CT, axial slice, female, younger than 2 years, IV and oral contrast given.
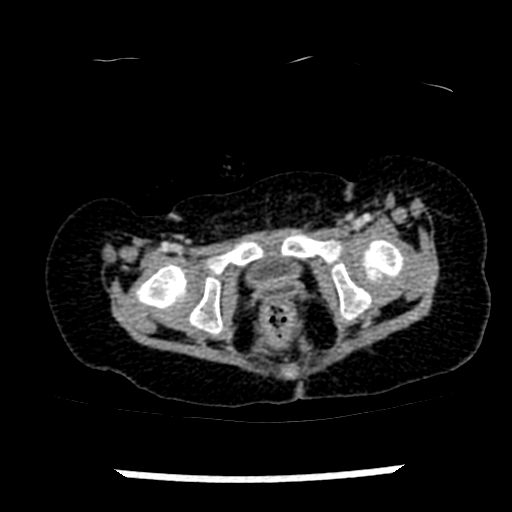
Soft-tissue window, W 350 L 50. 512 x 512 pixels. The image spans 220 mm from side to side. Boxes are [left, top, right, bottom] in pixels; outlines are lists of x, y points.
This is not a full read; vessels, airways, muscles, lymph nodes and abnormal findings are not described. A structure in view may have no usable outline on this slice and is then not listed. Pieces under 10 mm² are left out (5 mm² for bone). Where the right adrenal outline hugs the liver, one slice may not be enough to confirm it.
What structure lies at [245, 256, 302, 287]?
Urinary bladder.
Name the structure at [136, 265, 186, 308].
Right proximal femur.
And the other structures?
Rectum: [258, 298, 301, 352]
Uterus and cervix: [253, 280, 301, 298]
Left proximal femur: [361, 239, 402, 282]
Other bones: [190, 278, 221, 333]; outline 250,242 254,243 261,250 261,256 252,259 244,264 237,264 230,261 223,267 219,273 217,273 210,266 214,263 220,262 221,256 231,252 243,243; [282, 236, 340, 261]; outline 335,264 342,264 349,279 354,285 362,289 370,297 370,301 367,306 349,319 341,311 340,294 336,282 330,273 330,269
Outer skin contour: outline 391,155 420,158 452,173 471,194 481,219 481,276 487,298 485,316 473,349 448,369 372,393 336,393 304,399 221,405 155,393 118,369 83,361 66,340 48,297 46,268 50,248 60,228 83,205 97,199 116,199 127,204 139,216 159,217 188,198 237,192 278,174 327,173 339,177 345,185 355,184 368,161